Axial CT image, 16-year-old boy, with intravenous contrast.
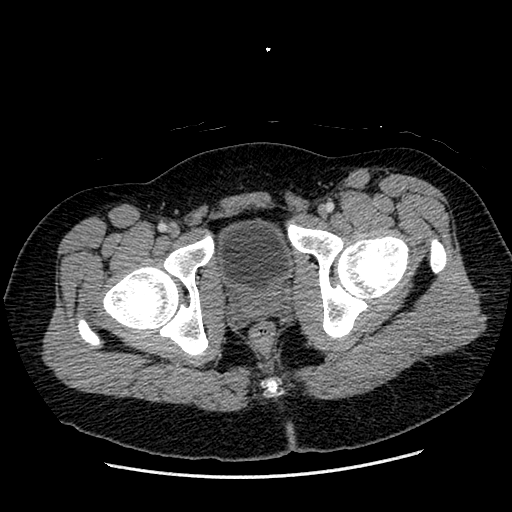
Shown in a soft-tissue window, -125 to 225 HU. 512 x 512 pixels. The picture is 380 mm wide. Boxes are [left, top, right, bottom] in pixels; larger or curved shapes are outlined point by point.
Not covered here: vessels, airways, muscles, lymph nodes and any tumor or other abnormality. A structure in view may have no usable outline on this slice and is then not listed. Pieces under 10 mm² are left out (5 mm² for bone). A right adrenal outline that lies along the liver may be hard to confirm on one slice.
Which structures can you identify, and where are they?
Urinary bladder: outline 250,220 265,221 274,225 283,238 287,250 288,265 285,275 273,288 260,294 245,294 233,289 224,277 220,265 222,234 231,226
Right femoral head: outline 82,321 85,322 91,332 97,337 98,342 96,344 86,341 78,334 77,326; outline 149,267 161,270 172,278 177,290 177,306 171,318 161,326 132,327 114,317 104,307 103,300 108,291 128,273
Left proximal femur: outline 385,237 395,237 406,244 408,251 403,273 395,284 381,296 374,299 356,297 346,289 339,275 340,259 348,247 360,240; [430, 241, 445, 273]
Other bones: outline 206,237 211,239 213,250 207,262 195,269 193,277 199,296 201,322 207,346 200,353 191,354 171,338 162,335 159,329 172,318 179,301 176,284 165,271 164,263 179,248; [261, 376, 285, 398]; outline 292,225 311,230 322,230 336,236 341,241 344,251 334,258 329,267 329,283 333,287 341,283 351,295 363,300 366,307 356,316 350,330 340,337 334,337 324,329 320,265 312,253 301,251 292,243 288,234
Outer skin contour: outline 250,142 286,144 325,156 345,156 383,148 411,148 429,155 472,187 511,251 509,297 495,344 475,386 455,407 391,439 357,449 332,453 298,452 249,463 187,461 149,455 91,437 71,427 58,417 32,379 18,349 4,302 12,269 26,239 55,206 78,192 110,184 145,182 196,154